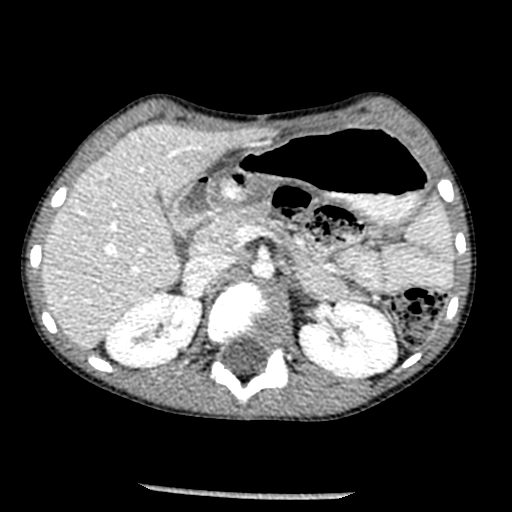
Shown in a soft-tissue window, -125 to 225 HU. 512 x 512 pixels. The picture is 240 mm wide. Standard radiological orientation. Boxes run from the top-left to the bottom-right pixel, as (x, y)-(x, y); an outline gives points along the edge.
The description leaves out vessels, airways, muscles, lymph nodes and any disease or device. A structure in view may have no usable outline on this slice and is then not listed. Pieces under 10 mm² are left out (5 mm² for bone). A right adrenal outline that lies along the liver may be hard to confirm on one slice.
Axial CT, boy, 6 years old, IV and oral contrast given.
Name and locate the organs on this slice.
[{"structure": "spinal canal", "location": ["outline (240, 335) (253, 336) (258, 338) (264, 344) (267, 352) (265, 359) (259, 365) (246, 371) (240, 370) (235, 367) (229, 361) (225, 354) (225, 347) (227, 343) (233, 338)"]},
{"structure": "liver", "location": ["outline (156, 123) (205, 130) (271, 128) (277, 132) (271, 137) (224, 150) (174, 193) (167, 202) (165, 214) (179, 263) (177, 280) (167, 287) (146, 293) (125, 307) (109, 320) (99, 342) (82, 348) (61, 330) (44, 296) (41, 268) (48, 231) (79, 176) (127, 133)"]},
{"structure": "stomach", "location": ["outline (346, 125) (386, 128) (399, 137) (428, 169) (429, 188) (407, 222) (393, 226) (375, 223) (345, 203) (290, 179) (269, 181) (240, 202) (231, 200) (222, 191) (217, 173) (219, 168) (242, 152) (268, 146) (295, 134)"]},
{"structure": "pancreas", "location": ["outline (261, 201) (266, 202) (269, 207) (263, 220) (258, 224) (240, 228) (232, 238) (232, 241) (236, 245) (246, 249) (247, 251) (244, 254) (235, 254) (228, 251) (208, 252) (196, 255) (187, 254) (186, 249) (188, 243) (199, 227) (240, 206)", "outline (280, 235) (287, 237) (322, 270) (339, 278) (347, 287) (366, 294) (369, 297) (369, 301) (367, 302) (356, 298) (342, 296) (321, 297) (311, 293) (300, 281) (290, 250)"]},
{"structure": "duodenum", "location": ["outline (208, 172) (213, 173) (217, 180) (219, 192) (234, 207) (201, 221) (194, 226) (183, 230) (175, 230) (168, 217) (170, 202) (199, 176)"]},
{"structure": "small intestine", "location": ["outline (433, 189) (443, 203) (451, 229) (454, 252) (451, 286) (409, 284) (393, 293) (381, 295) (361, 288) (330, 265) (329, 256) (368, 240) (372, 226) (393, 230) (411, 222)"]},
{"structure": "large intestine", "location": ["outline (273, 182) (297, 184) (352, 211) (365, 222) (367, 231) (364, 238) (339, 251) (321, 256) (315, 254) (305, 245) (299, 232) (273, 212) (263, 195) (264, 186)", "outline (410, 287) (423, 287) (433, 291) (446, 290) (449, 292) (443, 313) (435, 329) (422, 346) (416, 350) (405, 345) (392, 317) (378, 301) (383, 297) (390, 298)"]},
{"structure": "right kidney", "location": ["outline (159, 292) (195, 298) (201, 304) (201, 318) (186, 348) (171, 360) (151, 367) (134, 367) (114, 359) (105, 346) (106, 333) (112, 321) (138, 301)"]},
{"structure": "left kidney", "location": ["outline (340, 301) (371, 307) (387, 319) (397, 350) (395, 362) (389, 368) (363, 378) (348, 378) (320, 367) (305, 355) (299, 340) (302, 322) (320, 324) (337, 339) (341, 330) (334, 322) (333, 308)"]},
{"structure": "bones", "location": ["(30, 245)-(41, 267)", "(42, 312)-(56, 333)", "(51, 187)-(66, 206)", "(88, 356)-(112, 371)", "outline (240, 283) (255, 287) (259, 291) (261, 299) (265, 301) (263, 305) (267, 308) (254, 312) (250, 316) (251, 324) (246, 326) (248, 329) (243, 331) (239, 329) (237, 333) (232, 336) (228, 335) (224, 337) (223, 341) (213, 340) (208, 333) (209, 317) (212, 307) (222, 293) (228, 288)", "outline (278, 349) (282, 353) (282, 359) (287, 374) (287, 381) (281, 387) (276, 386) (274, 388) (262, 388) (250, 395) (244, 401) (239, 399) (227, 386) (218, 383) (211, 376) (214, 363) (219, 362) (236, 378) (240, 386) (245, 388) (255, 377) (265, 371) (268, 359)", "(402, 353)-(420, 367)", "(438, 180)-(453, 201)", "(447, 297)-(458, 318)", "(455, 233)-(465, 253)"]},
{"structure": "skin surface", "location": ["outline (363, 92) (379, 92) (395, 98) (425, 124) (453, 167) (471, 212) (476, 252) (471, 307) (453, 346) (426, 374) (380, 403) (332, 421) (206, 419) (167, 413) (115, 395) (74, 373) (48, 349) (32, 323) (24, 298) (20, 271) (22, 244) (42, 194) (77, 146) (99, 124) (127, 104) (151, 94) (174, 95) (225, 111) (268, 113) (318, 106)"]}]